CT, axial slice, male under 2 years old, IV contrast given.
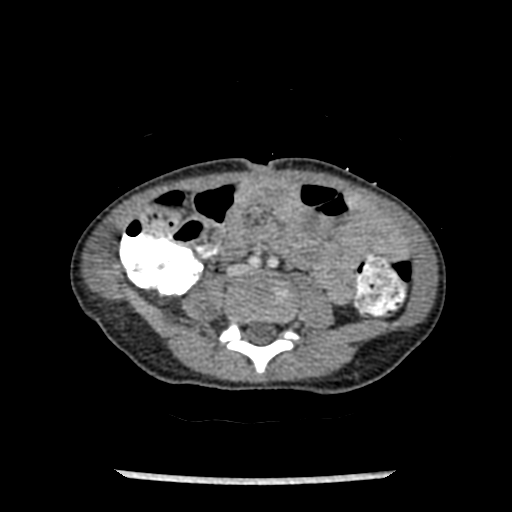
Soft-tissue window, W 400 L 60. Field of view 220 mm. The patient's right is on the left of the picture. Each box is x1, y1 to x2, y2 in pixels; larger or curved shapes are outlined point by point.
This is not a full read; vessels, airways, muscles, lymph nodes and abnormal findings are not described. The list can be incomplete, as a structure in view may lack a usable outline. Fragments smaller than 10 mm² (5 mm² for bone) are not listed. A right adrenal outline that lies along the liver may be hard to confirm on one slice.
Anatomy:
- Small bowel: outline [236, 179, 314, 181, 355, 192, 393, 224, 410, 255, 389, 259, 376, 252, 363, 254, 353, 264, 352, 295, 346, 303, 339, 304, 327, 296, 312, 269, 293, 263, 267, 240, 250, 240, 245, 254, 240, 257, 216, 255, 201, 259, 192, 245, 167, 237, 182, 223, 190, 206, 190, 189, 193, 186]; area 30.0 cm²
- Large bowel: outline [178, 187, 185, 188, 189, 193, 185, 214, 173, 230, 155, 237, 191, 249, 204, 266, 201, 276, 184, 294, 167, 296, 153, 288, 139, 288, 133, 283, 120, 259, 119, 247, 125, 226, 135, 215, 143, 213, 141, 209, 144, 204, 153, 196]; outline [367, 254, 378, 254, 390, 261, 410, 258, 413, 262, 413, 275, 407, 299, 393, 316, 386, 319, 363, 317, 358, 314, 352, 304, 355, 292, 354, 265]; area 17.0 cm²
- Bone: outline [233, 324, 237, 327, 240, 333, 239, 338, 241, 340, 259, 347, 267, 346, 279, 339, 284, 339, 285, 333, 289, 331, 294, 333, 298, 337, 297, 339, 291, 338, 289, 340, 292, 343, 292, 347, 288, 350, 280, 351, 274, 355, 266, 363, 264, 370, 262, 372, 258, 372, 253, 360, 249, 356, 239, 351, 229, 349, 227, 347, 228, 342, 221, 341, 220, 336, 222, 333]
- Body surface (skin): outline [290, 157, 322, 161, 366, 179, 397, 197, 424, 222, 439, 247, 445, 269, 443, 305, 432, 330, 410, 354, 379, 379, 335, 394, 225, 390, 176, 384, 142, 370, 112, 343, 76, 299, 71, 282, 71, 262, 85, 229, 124, 193, 185, 166, 217, 159, 266, 161]